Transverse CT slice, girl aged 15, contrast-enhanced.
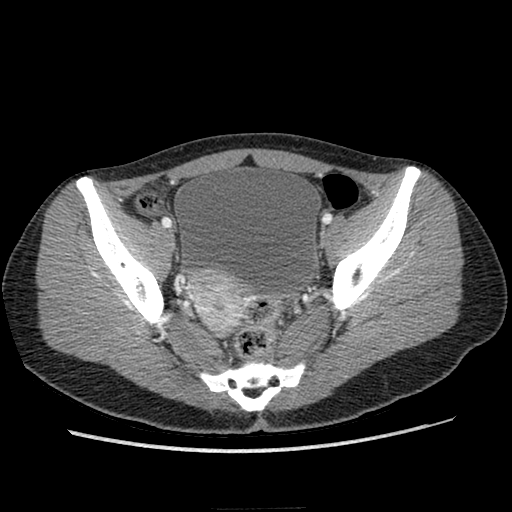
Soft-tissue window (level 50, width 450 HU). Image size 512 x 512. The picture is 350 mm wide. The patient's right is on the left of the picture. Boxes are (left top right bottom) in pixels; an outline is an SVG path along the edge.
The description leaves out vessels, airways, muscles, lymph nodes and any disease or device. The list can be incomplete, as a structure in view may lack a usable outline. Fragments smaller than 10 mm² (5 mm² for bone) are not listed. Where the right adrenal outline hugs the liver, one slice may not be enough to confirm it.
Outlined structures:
- Large bowel: (134 191 164 214); (320 172 360 211)
- Bladder: outline M245 167L292 173L310 183L319 195L315 224V275L308 284L290 293L261 296L222 270L212 268L192 273L183 270L181 234L175 208L178 190L200 176Z
- Uterus with cervix: outline M206 271L225 273L233 277L241 288L242 306L239 322L236 328L225 336L213 334L201 320L194 305L191 280L195 274Z
- Rectum: (234 298 279 359)
- Bone: outline M83 177L92 181L104 207L105 215L125 248L140 264L146 266L156 279L163 300L162 312L156 321L145 318L136 309L97 250L88 208L76 185V182Z; outline M251 363H262L264 365L274 363L283 369H292L299 364H302L304 367L295 386H283L262 409L250 411L244 409L226 390L219 392L212 391L201 377L203 373L216 376L227 370H237Z with a hole M271 376L276 377L280 381L277 387H269L259 397L253 399L246 397L242 393V387L251 388L265 385Z with a hole M230 379L236 382L237 387L235 389L229 387Z; outline M411 166L417 168L420 174L412 188L406 226L398 246L357 300L342 310L338 309L335 307L336 299L332 292L337 265L365 245L378 229L391 207L406 168Z
- Body surface (skin): outline M248 132H279L316 138L368 154L414 160L440 174L475 214L501 265L509 296L496 332L472 350L443 381L427 391L344 425L290 435H173L96 413L41 381L27 367L16 344L1 295V274L24 229L45 199L60 183L79 172L126 164L191 140Z